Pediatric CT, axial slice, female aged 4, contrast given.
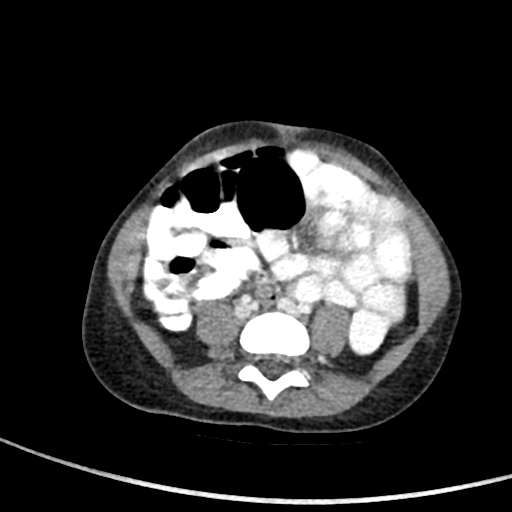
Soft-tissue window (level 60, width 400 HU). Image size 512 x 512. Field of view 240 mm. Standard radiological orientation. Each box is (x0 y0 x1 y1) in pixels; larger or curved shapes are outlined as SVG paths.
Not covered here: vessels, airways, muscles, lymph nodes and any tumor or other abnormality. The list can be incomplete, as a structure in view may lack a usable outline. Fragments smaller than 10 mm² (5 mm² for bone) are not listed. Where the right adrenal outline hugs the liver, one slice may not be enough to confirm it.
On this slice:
| Organ or tissue | Where |
|---|---|
| Large intestine | outline M146 254L159 261L176 254L192 256L197 259L198 269L190 290L191 319L186 329L179 331L167 329L145 300L142 292V268Z; outline M262 144H276L288 149L285 155L273 156L288 162L305 187L307 210L297 224L299 247L296 250L292 249L287 235L282 231L268 230L257 235L251 234L235 204V184L241 168L225 169L216 165L225 156Z; 20.0 cm² |
| Small intestine | outline M295 149L310 150L321 159L350 170L375 191L397 199L405 207L412 250V271L406 287V314L369 355L354 353L348 344L352 312L346 307L324 300L303 303L288 296L264 305L248 290L224 300L197 302L193 298V285L199 274L200 259L179 252L159 259L148 249V224L160 193L184 172L207 165L237 172L232 192L233 206L253 238L267 232H278L286 237L294 253L314 252L317 249L314 229L303 223L309 207L306 185L287 158Z; 62.4 cm² |
| Bones | outline M248 365H251L256 368L266 379L270 381H275L284 374L294 370H297L301 373L305 372L308 376L306 377L308 384L306 386L289 385L281 390L272 399H269L263 390L254 381L242 380L238 376L239 372Z; (240 313 309 356) |
| Skin surface | outline M236 120H266L326 128L369 144L400 174L447 243L461 285V308L455 333L430 385L392 419L365 430L329 435L197 423L149 413L125 403L106 389L91 369L82 342V317L94 261L108 230L131 198L177 150L203 131Z |